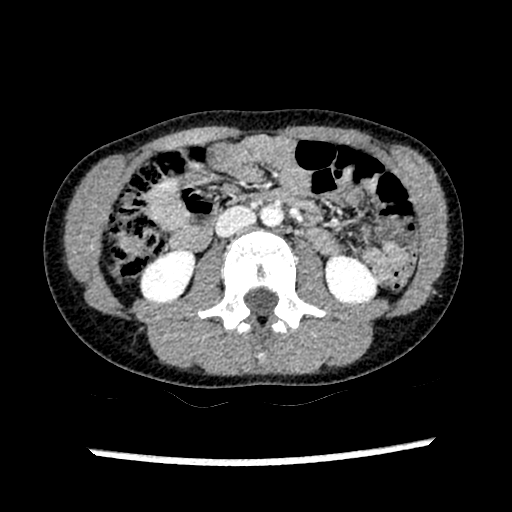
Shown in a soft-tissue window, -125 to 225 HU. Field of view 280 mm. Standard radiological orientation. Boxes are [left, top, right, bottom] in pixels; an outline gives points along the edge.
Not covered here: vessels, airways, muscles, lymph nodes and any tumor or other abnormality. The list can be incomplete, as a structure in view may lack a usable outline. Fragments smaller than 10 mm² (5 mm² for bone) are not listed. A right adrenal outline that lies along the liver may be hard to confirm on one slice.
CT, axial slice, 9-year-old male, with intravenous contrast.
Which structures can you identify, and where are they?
- Large bowel: outline 201,146 205,149 204,162 191,162 185,171 166,176 144,193 143,213 164,231 169,247 137,276 123,281 116,272 104,226 116,194 128,176 147,159 170,150; outline 414,251 417,252 417,260 415,268 410,278 400,290 392,291 388,286 388,282 392,274 398,264 406,260
- Right kidney: [140, 250, 194, 304]
- Small bowel: outline 250,134 278,134 348,143 368,152 402,179 413,204 417,244 396,264 383,286 377,283 367,266 350,255 320,255 304,233 305,216 299,207 278,201 250,199 245,194 224,201 206,249 195,252 171,248 168,234 144,211 146,194 169,176 185,173 190,164 205,164 206,147 213,142 221,139 236,141
- Left kidney: [325, 256, 375, 303]
- Bone: outline 256,231 273,234 287,244 296,258 296,295 303,302 325,312 324,315 304,313 297,327 292,328 284,321 286,330 276,331 272,325 279,320 283,321 274,312 279,296 262,284 252,286 243,296 249,314 239,323 249,325 245,331 240,332 236,326 227,329 218,315 199,316 199,311 212,308 224,298 223,267 229,246 243,235
- Body surface (skin): outline 296,108 341,112 404,132 424,144 445,168 459,201 463,257 455,292 435,326 412,349 391,363 349,381 315,386 252,385 209,389 171,385 119,367 87,346 67,324 52,297 43,255 48,212 60,185 74,166 109,142 185,114 209,110